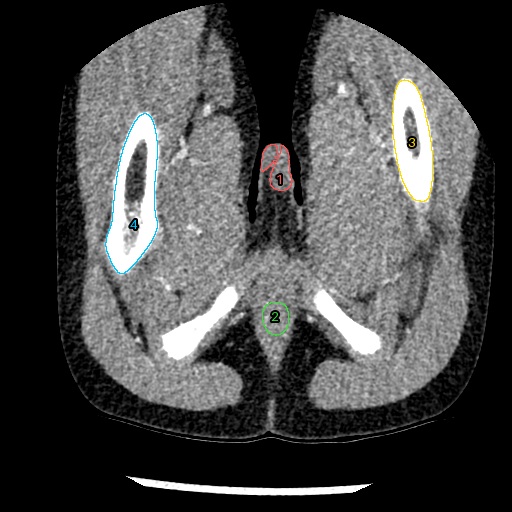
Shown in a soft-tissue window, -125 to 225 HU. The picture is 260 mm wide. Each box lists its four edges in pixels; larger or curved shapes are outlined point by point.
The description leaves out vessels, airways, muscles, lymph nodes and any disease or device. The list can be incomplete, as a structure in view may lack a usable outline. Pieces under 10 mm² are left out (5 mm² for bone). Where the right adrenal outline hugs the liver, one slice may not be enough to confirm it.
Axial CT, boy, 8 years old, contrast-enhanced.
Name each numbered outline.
1: gonad
2: rectum
3: upper left femur
4: upper right femur
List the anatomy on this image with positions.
Upper right femur: outline (143, 113) (151, 117) (157, 140) (154, 182) (157, 228) (137, 261) (127, 271) (119, 273) (110, 261) (105, 242) (112, 220) (122, 149) (134, 121); area 14.9 cm²
Gonad: outline (270, 144) (275, 144) (277, 146) (278, 154) (280, 152) (280, 145) (283, 145) (288, 152) (289, 172) (292, 181) (291, 185) (287, 189) (278, 190) (270, 185) (269, 178) (274, 165) (273, 162) (266, 169) (263, 171) (261, 170) (262, 153) (264, 149); area 2.7 cm²
Rectum: outline (270, 302) (280, 302) (286, 306) (288, 311) (287, 327) (282, 333) (276, 335) (271, 334) (266, 330) (262, 320) (262, 311) (265, 305); area 1.9 cm²
Upper left femur: outline (404, 79) (412, 82) (420, 94) (431, 141) (432, 181) (429, 196) (424, 201) (413, 199) (407, 191) (400, 175) (394, 148) (393, 99) (398, 82); area 9.7 cm²
Remaining bones: outline (230, 286) (233, 287) (237, 294) (237, 299) (233, 306) (203, 335) (189, 354) (179, 359) (169, 357) (168, 353) (163, 349) (162, 336) (181, 324) (206, 313) (212, 307) (217, 297); outline (320, 290) (324, 290) (349, 318) (374, 332) (379, 337) (379, 348) (373, 353) (367, 354) (363, 354) (355, 350) (348, 343) (341, 332) (316, 308) (314, 298)
Body surface (skin): outline (207, 4) (221, 6) (231, 20) (253, 88) (260, 128) (268, 140) (281, 141) (288, 135) (302, 50) (312, 22) (324, 13) (363, 24) (407, 50) (450, 90) (475, 125) (491, 159) (494, 174) (493, 256) (487, 317) (471, 377) (454, 402) (435, 417) (393, 433) (327, 442) (300, 442) (275, 437) (242, 442) (204, 441) (161, 433) (116, 419) (93, 406) (74, 381) (62, 347) (57, 310) (56, 163) (64, 92) (90, 61) (117, 41) (157, 20)